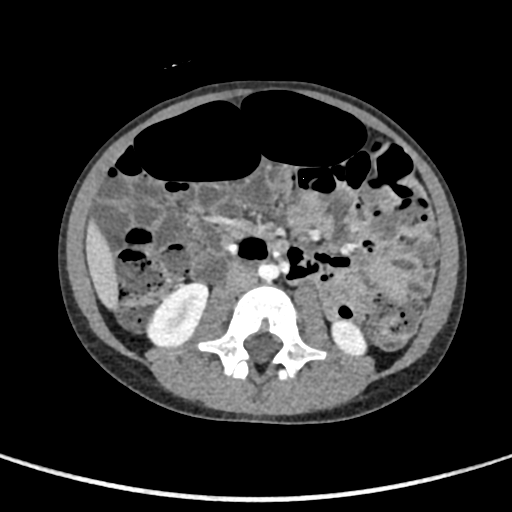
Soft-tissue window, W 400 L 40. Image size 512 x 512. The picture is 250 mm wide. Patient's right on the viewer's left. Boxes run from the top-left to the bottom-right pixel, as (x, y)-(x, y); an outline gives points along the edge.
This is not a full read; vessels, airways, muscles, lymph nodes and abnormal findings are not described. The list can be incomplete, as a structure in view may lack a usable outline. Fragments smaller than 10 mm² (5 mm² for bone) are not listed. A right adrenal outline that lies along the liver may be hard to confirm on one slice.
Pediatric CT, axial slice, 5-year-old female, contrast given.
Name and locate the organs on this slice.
Liver at (86, 218)-(117, 309). Small intestine at outline (376, 137) (400, 144) (413, 159) (415, 177) (425, 189) (433, 209) (439, 257) (434, 264) (435, 274) (427, 297) (412, 294) (398, 299) (390, 291) (377, 288) (363, 308) (359, 323) (343, 318) (329, 320) (315, 286) (309, 282) (291, 285) (284, 277) (288, 262) (274, 249) (270, 261) (235, 267) (221, 284) (199, 282) (190, 277) (194, 257) (183, 242) (173, 240) (156, 249) (152, 229) (133, 225) (124, 232) (121, 243) (112, 254) (106, 236) (90, 213) (92, 198) (104, 174) (130, 143) (142, 170) (155, 180) (177, 184) (221, 184) (247, 178) (259, 169) (263, 161) (291, 168) (333, 167) (368, 147). Large intestine: outline (135, 227) (151, 231) (153, 248) (157, 252) (170, 243) (180, 242) (192, 258) (188, 273) (160, 301) (145, 328) (139, 332) (126, 329) (118, 322) (115, 314) (118, 304) (115, 255) (123, 244) (126, 233); outline (272, 88) (302, 92) (355, 115) (367, 128) (365, 144) (354, 155) (335, 165) (294, 166) (263, 159) (246, 177) (213, 183) (165, 181) (152, 177) (141, 166) (132, 139) (144, 126) (209, 100) (224, 99) (236, 103) (250, 92); outline (377, 290) (386, 291) (399, 301) (418, 296) (424, 302) (424, 310) (414, 334) (402, 346) (390, 351) (374, 345) (364, 329) (364, 312). Right kidney: outline (188, 284) (202, 284) (208, 290) (207, 298) (194, 330) (185, 341) (177, 345) (165, 346) (155, 343) (147, 334) (147, 328) (152, 316) (168, 295). Left kidney: (332, 320)-(366, 355). Skeleton: outline (262, 286) (276, 288) (288, 297) (295, 312) (295, 325) (302, 342) (310, 348) (325, 352) (324, 358) (307, 360) (291, 377) (288, 375) (280, 378) (280, 371) (286, 367) (282, 363) (274, 363) (273, 359) (284, 343) (269, 330) (258, 329) (243, 340) (242, 345) (248, 355) (244, 361) (247, 373) (243, 378) (228, 375) (216, 352) (198, 347) (201, 342) (220, 339) (227, 332) (241, 298). Outer skin contour: outline (229, 82) (277, 88) (315, 86) (359, 100) (399, 126) (435, 165) (451, 192) (460, 217) (466, 252) (465, 293) (459, 321) (445, 354) (431, 374) (410, 392) (379, 409) (342, 421) (309, 424) (221, 421) (185, 415) (142, 397) (111, 376) (89, 354) (70, 322) (60, 287) (58, 239) (68, 198) (80, 174) (110, 138) (149, 110) (194, 90).